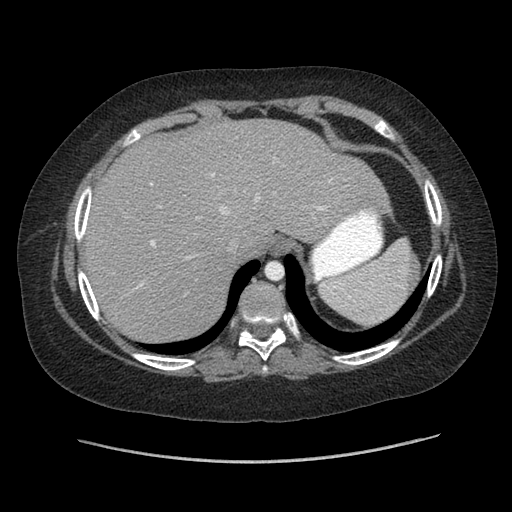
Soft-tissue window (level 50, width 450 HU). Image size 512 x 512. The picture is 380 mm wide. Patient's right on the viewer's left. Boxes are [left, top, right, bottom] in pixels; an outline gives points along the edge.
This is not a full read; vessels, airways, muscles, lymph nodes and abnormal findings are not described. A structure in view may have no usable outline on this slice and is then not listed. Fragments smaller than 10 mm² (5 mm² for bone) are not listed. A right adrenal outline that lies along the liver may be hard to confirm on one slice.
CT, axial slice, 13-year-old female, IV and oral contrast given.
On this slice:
Liver: outline 244,119 274,119 297,124 318,135 331,151 358,158 381,183 389,200 391,217 387,217 373,202 365,201 344,213 312,240 276,231 270,236 261,256 235,269 223,309 208,328 190,337 159,343 139,341 123,334 101,309 86,266 86,229 101,178 125,149 147,136; [409, 255, 420, 293]
Right lung: outline 252,260 258,262 258,269 249,278 241,290 235,308 223,328 208,343 187,353 159,353 147,347 147,345 150,344 171,344 174,342 191,340 208,331 217,323 226,310 230,286 235,274 245,264
Vertebral canal: [254, 324, 270, 337]
Esophagus: [269, 235, 289, 256]
Left lung: outline 287,255 291,255 299,265 303,276 303,290 314,313 328,326 339,332 363,332 383,324 400,310 423,280 425,280 425,287 411,316 393,334 369,347 341,351 315,338 303,326 290,307 286,298 286,269 284,266 284,259
Stomach: outline 366,206 375,208 381,218 383,243 379,251 367,262 350,271 315,281 310,268 310,256 316,242 348,214
Spleen: outline 401,238 407,239 409,245 407,294 402,304 388,317 374,324 361,324 332,308 320,296 318,286 321,281 343,276 378,258
Bone: [74, 189, 91, 239]; outline 81,272 87,278 97,303 97,318 95,318 92,315 82,296 78,280 78,276; [123, 130, 139, 145]; outline 135,354 185,359 191,360 193,361 193,363 178,369 166,370 140,361 134,356; outline 277,329 281,330 285,339 284,341 276,345 269,352 265,359 254,348 249,345 239,344 241,334 244,331 250,334 254,339 261,342 265,342 271,337; [250, 316, 272, 321]; [263, 366, 267, 371]; [283, 314, 297, 333]; outline 392,341 397,341 397,343 388,352 374,360 358,364 350,364 337,361 334,358 337,356 347,356 350,354 368,350; outline 380,121 382,121 391,130 393,133 393,138 391,139 377,130 375,126; [425, 182, 441, 223]; outline 438,256 441,259 441,269 439,277 433,291 430,295 428,295 428,281 430,273 434,261
Body surface (skin): outline 290,66 347,68 386,78 418,99 462,152 487,203 497,254 491,310 471,353 447,379 421,393 295,421 224,423 136,413 91,403 62,387 44,370 30,346 17,261 18,233 24,207 47,161 90,113 119,91 141,80 188,70